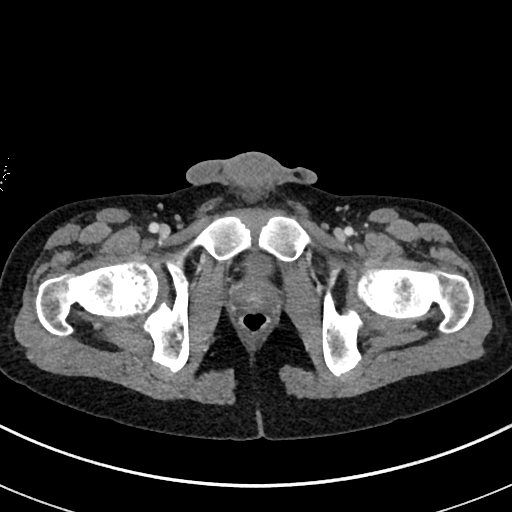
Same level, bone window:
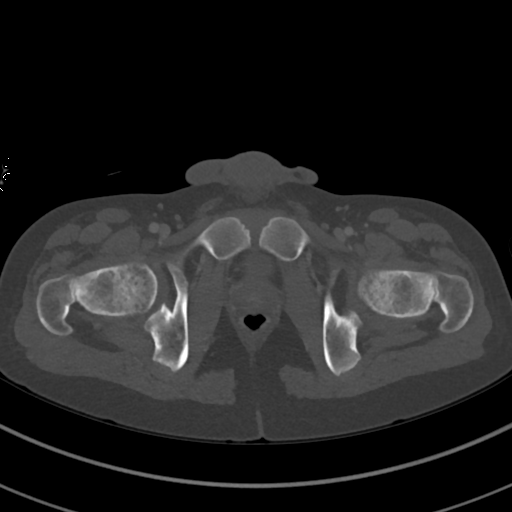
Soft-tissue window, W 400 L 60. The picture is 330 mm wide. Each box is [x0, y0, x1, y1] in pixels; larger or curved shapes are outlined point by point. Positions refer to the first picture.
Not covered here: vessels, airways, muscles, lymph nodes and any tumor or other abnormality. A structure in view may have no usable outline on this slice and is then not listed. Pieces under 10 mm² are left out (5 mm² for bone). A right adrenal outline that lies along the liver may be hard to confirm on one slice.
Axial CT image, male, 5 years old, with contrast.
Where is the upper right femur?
Outline 130,262 147,265 156,276 157,290 148,311 103,315 89,311 75,301 69,305 64,318 72,328 70,333 56,334 42,324 37,313 36,299 38,290 45,281 64,274 81,275.
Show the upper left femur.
Outline 380,269 421,272 436,270 465,278 473,294 473,306 468,319 455,331 441,331 439,326 445,315 440,305 433,300 424,313 415,316 389,316 374,311 359,297 357,287 366,271.
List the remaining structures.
Gonads: [187, 161, 220, 183]; [299, 168, 316, 182]
Prostate gland: [233, 282, 276, 310]
Rectum: [238, 311, 269, 335]
Bladder: [244, 252, 274, 278]
Remaining bones: outline 170,261 180,267 179,269 187,283 188,357 185,363 174,372 167,366 152,359 154,341 144,327 147,319 163,303 170,310 174,306 176,289 168,267; [194, 216, 250, 259]; [259, 216, 309, 261]; [322, 293, 361, 375]
Body surface (skin): outline 245,152 260,152 287,166 310,168 318,175 318,184 334,194 425,200 464,219 491,250 510,289 510,372 464,397 416,417 362,433 288,443 266,439 198,441 137,431 47,399 1,374 1,266 34,223 54,209 80,200 172,192 183,185 185,171 191,165